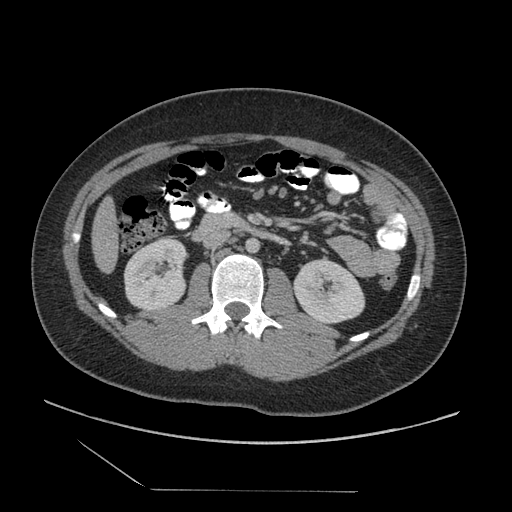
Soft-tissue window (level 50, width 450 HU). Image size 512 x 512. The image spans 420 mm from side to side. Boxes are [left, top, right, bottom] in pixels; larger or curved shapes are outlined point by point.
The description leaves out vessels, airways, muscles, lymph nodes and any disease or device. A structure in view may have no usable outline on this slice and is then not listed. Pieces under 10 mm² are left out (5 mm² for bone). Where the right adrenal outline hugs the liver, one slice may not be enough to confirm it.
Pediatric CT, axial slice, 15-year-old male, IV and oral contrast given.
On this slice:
- Spinal canal: [225, 301, 249, 319]
- Liver: [91, 195, 118, 274]; 11.2 cm²
- Duodenum: outline 228,212 237,214 250,224 288,240 291,245 285,245 261,238 234,226 215,228 208,231 200,240 197,241 193,239 192,236 205,214; 8.3 cm²
- Small intestine: outline 191,148 210,148 222,151 227,156 228,165 221,173 208,168 206,175 196,180 187,192 187,196 194,201 199,192 209,189 225,199 231,208 206,210 198,206 190,226 179,231 174,229 169,221 166,207 154,183 177,153; [236, 147, 322, 191]; [323, 165, 360, 205]; outline 368,182 376,183 393,199 408,225 408,239 399,252 401,261 394,270 359,276 351,271 343,259 326,243 326,240 334,236 349,235 360,239 372,250 378,249 375,234 378,225 372,219 373,208 361,199 362,189; 74.3 cm²
- Large intestine: [119, 191, 169, 257]; [379, 272, 397, 292]; 16.5 cm²
- Right kidney: outline 167,237 181,242 186,248 182,266 184,291 173,304 163,309 138,307 129,300 126,294 124,286 126,266 137,251; 24.3 cm²
- Left kidney: outline 320,259 340,266 350,273 359,284 364,296 364,306 356,316 335,322 318,321 308,315 299,303 294,291 295,279 306,263; 23.0 cm²
- Bones: [73, 234, 79, 240]; [99, 304, 115, 316]; outline 235,254 251,258 260,267 263,280 261,310 264,314 268,313 269,317 281,327 269,324 264,327 258,337 249,333 245,328 248,323 242,320 249,313 249,306 237,300 230,301 224,306 224,311 230,318 225,322 226,327 223,331 212,333 205,321 192,323 193,319 206,314 212,308 214,272 222,260; [351, 332, 367, 341]; [408, 275, 419, 298]
- Skin surface: outline 220,88 293,90 356,108 406,138 439,177 451,199 463,234 467,265 465,289 459,316 446,347 433,365 411,384 372,405 344,415 281,417 245,407 149,399 86,375 69,363 49,340 34,302 31,261 38,219 58,179 86,147 129,116 171,98